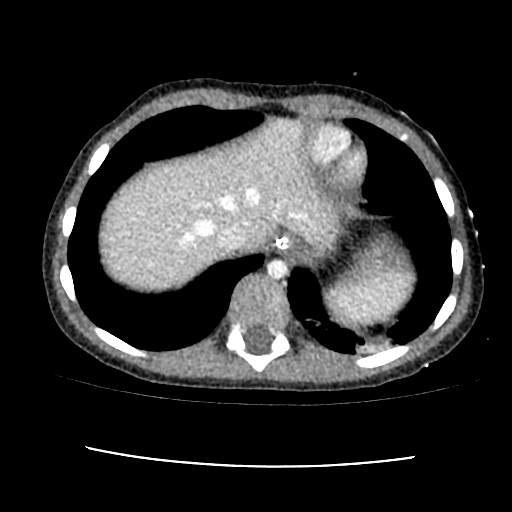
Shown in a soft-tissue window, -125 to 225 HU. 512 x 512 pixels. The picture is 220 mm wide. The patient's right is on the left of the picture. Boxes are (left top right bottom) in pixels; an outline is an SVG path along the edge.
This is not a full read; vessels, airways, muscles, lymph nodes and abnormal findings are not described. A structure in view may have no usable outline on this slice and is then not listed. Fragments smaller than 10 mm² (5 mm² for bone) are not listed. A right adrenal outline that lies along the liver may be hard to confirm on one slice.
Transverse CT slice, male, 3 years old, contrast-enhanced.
On this slice:
Spinal canal: (247 327 270 352)
Right lung: outline M188 106L249 111L259 114L260 119L230 137L204 143L190 151L146 159L122 179L105 200L97 219L95 254L101 273L112 286L128 294L171 296L185 290L221 262L251 256H260L262 260L258 267L236 281L225 312L206 335L175 349H143L97 325L85 313L74 288L68 262V241L84 190L110 151L139 124Z
Left lung: outline M297 269L305 270L315 281L317 297L325 314V319L340 330L352 332L358 339L353 344L351 352L331 349L310 332L312 326H308V324L316 328L322 326L326 331L328 330L325 323L317 315L300 319L294 314L288 298V281L292 277V273Z; outline M353 119L382 130L417 157L431 180L449 227V292L431 322L404 343H397L388 330L402 319L412 303L420 284V272L412 245L396 220L399 215L377 213L368 207L364 185L370 159L365 142L346 123Z
Heart: outline M312 119L340 122L353 131L365 147L367 167L357 202L352 207L339 205L327 197L316 185L304 164L301 152L302 131L305 124Z
Esophagus: (269 229 306 257)
Liver: outline M274 116H288L301 121L299 152L305 172L329 201L353 212L318 265L293 261L292 256L304 250L309 242L278 226L269 233L262 253L217 261L174 290L139 293L115 283L106 274L98 253L100 219L112 195L127 179L149 162L219 144Z
Spleen: outline M395 272L416 274L413 292L407 303L397 313L358 329L343 327L328 314L324 296L332 288Z
Stomach: outline M382 232H391L400 239L413 262V268L389 270L347 281H338V277L343 269L362 246L371 237Z
Bones: (60 266 74 299); (62 207 75 235); (88 144 108 173); outline M97 328L111 334L144 354L132 355L110 345L96 333Z; outline M236 325H239L240 334L244 343L243 350L247 354L256 356L270 354L273 351L272 344L279 333L283 335L287 340L289 347L283 353L269 361L260 371H258L234 349H230L227 345L229 336Z; outline M399 346L407 347V350L399 357L385 364L375 367H362L357 363L358 360L361 358H365L378 352Z; (434 296 455 328); (435 179 453 215); (452 240 463 273)
Skin surface: outline M196 78L348 86L393 106L429 133L467 196L483 266L479 310L470 329L455 347L419 371L385 385L344 392L291 393L205 390L151 383L101 362L66 335L48 302L43 277V245L50 212L68 172L89 140L144 93L162 84Z